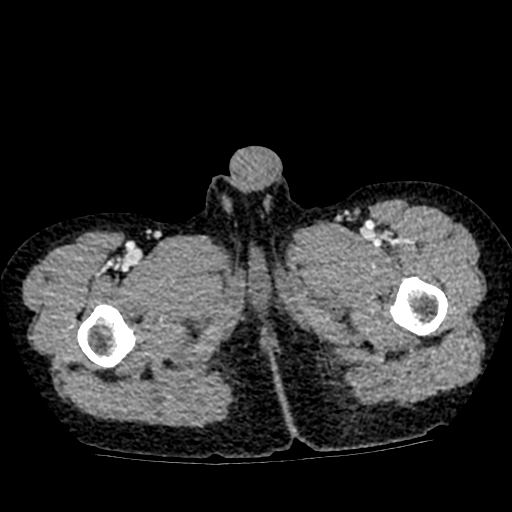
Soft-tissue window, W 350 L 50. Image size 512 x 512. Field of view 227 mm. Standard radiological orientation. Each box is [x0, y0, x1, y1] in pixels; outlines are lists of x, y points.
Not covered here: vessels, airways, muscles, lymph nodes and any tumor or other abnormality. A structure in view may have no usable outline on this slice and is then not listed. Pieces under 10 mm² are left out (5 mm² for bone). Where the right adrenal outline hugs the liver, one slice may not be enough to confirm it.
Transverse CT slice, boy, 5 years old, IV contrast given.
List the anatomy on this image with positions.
[{"structure": "right proximal femur", "location": ["outline 97,305 108,305 119,311 126,325 135,336 135,344 131,350 118,363 108,368 91,361 83,352 77,340 79,326 94,311"]},
{"structure": "left proximal femur", "location": ["[390, 276, 448, 334]"]},
{"structure": "outer skin contour", "location": ["outline 250,147 264,148 274,154 291,191 307,204 328,204 362,187 381,182 422,181 461,193 488,215 510,238 511,271 507,298 510,302 479,378 458,410 443,424 419,437 388,445 345,451 295,447 257,458 175,458 121,453 88,444 53,410 23,360 1,302 1,268 31,236 71,218 114,212 166,221 184,218 201,205 211,184 233,157"]}]